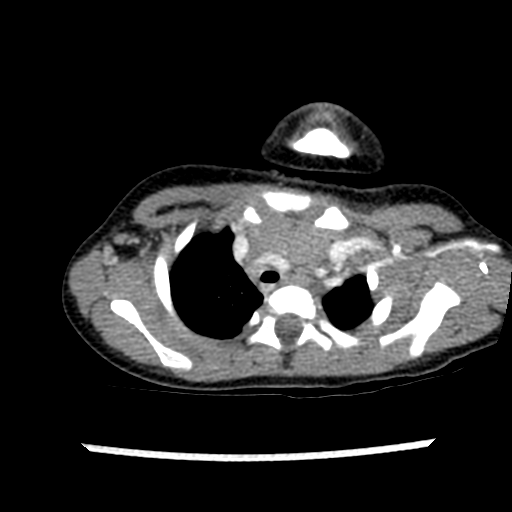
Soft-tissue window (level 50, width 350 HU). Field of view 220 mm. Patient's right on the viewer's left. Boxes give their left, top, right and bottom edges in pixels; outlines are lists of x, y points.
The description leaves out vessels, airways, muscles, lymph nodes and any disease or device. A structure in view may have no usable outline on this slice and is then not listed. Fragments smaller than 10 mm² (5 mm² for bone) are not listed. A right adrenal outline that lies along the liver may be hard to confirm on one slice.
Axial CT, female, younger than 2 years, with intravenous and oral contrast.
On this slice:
[{"structure": "right lung", "location": ["outline (225, 229) (233, 237) (233, 259) (258, 291) (259, 304) (238, 333) (218, 338) (201, 334) (184, 322) (172, 299) (170, 276) (180, 253) (193, 239)"]},
{"structure": "esophagus", "location": ["left=256, top=282, right=276, bottom=295"]},
{"structure": "spinal canal", "location": ["left=274, top=314, right=301, bottom=341"]},
{"structure": "left lung", "location": ["left=323, top=276, right=371, bottom=328"]},
{"structure": "bones", "location": ["outline (113, 300) (128, 301) (135, 309) (140, 321) (149, 334) (164, 347) (187, 358) (191, 363) (190, 367) (174, 367) (170, 365) (165, 365) (161, 361) (157, 352) (146, 336) (133, 323) (117, 314) (111, 308) (111, 303)", "left=154, top=258, right=169, bottom=309", "left=175, top=225, right=194, bottom=250", "left=244, top=207, right=260, bottom=223", "left=250, top=316, right=279, bottom=347", "left=251, top=312, right=259, bottom=323", "left=264, top=192, right=309, bottom=211", "left=268, top=285, right=315, bottom=318", "left=296, top=129, right=348, bottom=157", "left=299, top=324, right=331, bottom=349", "left=315, top=207, right=347, bottom=229", "left=321, top=322, right=354, bottom=347", "left=367, top=270, right=378, bottom=289", "left=373, top=298, right=391, bottom=324", "outline (437, 282) (442, 283) (452, 290) (458, 296) (459, 302) (445, 311) (439, 325) (425, 341) (421, 352) (417, 355) (413, 355) (410, 352) (410, 348) (416, 337) (414, 332) (403, 334) (383, 345) (380, 342) (380, 338) (396, 332) (412, 321) (418, 314) (426, 294)"]},
{"structure": "skin surface", "location": ["outline (180, 164) (246, 165) (249, 169) (258, 170) (273, 168) (286, 176) (325, 183) (333, 181) (349, 187) (377, 188) (392, 180) (415, 182) (446, 192) (485, 226) (510, 240) (511, 281) (507, 302) (510, 306) (497, 334) (486, 347) (431, 373) (337, 389) (243, 389) (199, 395) (161, 387) (121, 371) (101, 357) (72, 326) (62, 299) (64, 276) (78, 247) (132, 188) (148, 176)", "outline (314, 102) (340, 105) (363, 120) (381, 143) (385, 168) (375, 174) (355, 174) (300, 170) (265, 161) (260, 151) (270, 131) (293, 110)"]}]